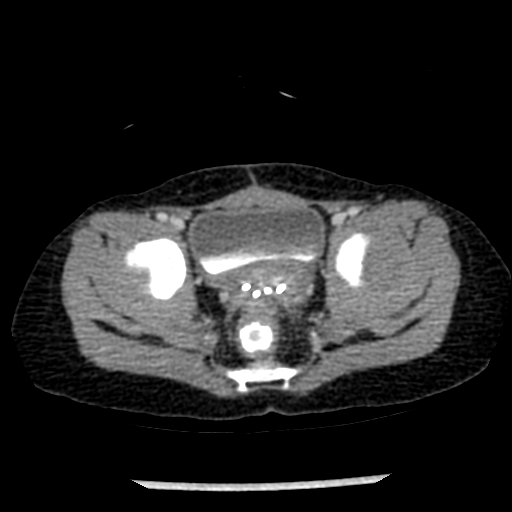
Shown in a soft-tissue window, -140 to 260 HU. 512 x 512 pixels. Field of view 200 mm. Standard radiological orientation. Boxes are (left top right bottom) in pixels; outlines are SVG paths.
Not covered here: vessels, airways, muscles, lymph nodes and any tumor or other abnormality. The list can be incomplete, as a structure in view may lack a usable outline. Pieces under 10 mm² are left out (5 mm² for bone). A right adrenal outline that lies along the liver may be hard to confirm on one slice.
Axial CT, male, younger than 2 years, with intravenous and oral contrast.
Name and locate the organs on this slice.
Bladder: outline M292 205L312 208L321 220L323 251L316 263L268 261L214 281L200 273L188 243V228L198 214Z
Rectum: outline M256 304L266 306L277 313L280 333L279 345L275 353L269 357L246 359L240 354L236 347L234 337L235 328L241 314L250 306Z
Prostate gland: outline M271 266H289L303 270L311 276L313 281L311 291L301 305L287 310H276L263 303L253 302L236 311H232L224 305L222 294L234 280L254 270Z
Bone: outline M160 238L171 240L177 245L183 255L186 269L182 284L167 299L156 298L149 292L150 273L147 268L130 266L126 260L128 252L136 244Z; outline M260 367H266L271 370L278 367L289 368L296 370V372L287 380L286 387L284 386L286 380L281 377L277 379L246 381L244 384L246 389L244 391L239 390L238 382L228 375V372L230 371L232 372L246 369L251 370Z; outline M354 234H361L367 240L361 261V273L359 276L360 283L356 286L350 285L349 282L336 269V257L341 245Z
Body surface (skin): outline M263 162L305 164L372 184L408 186L468 216L497 251L509 274L499 332L483 370L455 387L405 403L298 415L272 412L226 420L167 417L99 407L39 388L18 348L12 332V319L24 285L50 241L89 206L101 200L143 192L202 168Z